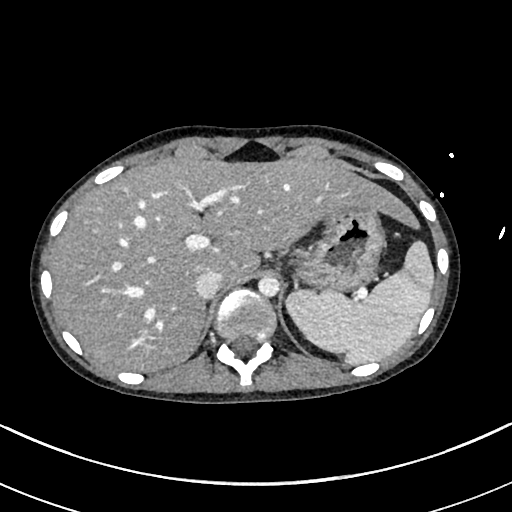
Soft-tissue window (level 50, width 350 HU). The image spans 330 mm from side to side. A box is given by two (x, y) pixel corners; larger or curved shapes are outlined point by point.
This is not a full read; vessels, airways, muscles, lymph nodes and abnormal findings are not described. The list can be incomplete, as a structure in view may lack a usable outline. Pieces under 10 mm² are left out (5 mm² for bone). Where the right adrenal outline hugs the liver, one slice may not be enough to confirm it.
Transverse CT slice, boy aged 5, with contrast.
Outlined structures:
Liver: outline (170, 161) (329, 164) (352, 172) (396, 197) (412, 212) (419, 227) (366, 206) (335, 209) (287, 245) (258, 251) (259, 265) (244, 275) (224, 281) (215, 271) (201, 273) (194, 286) (205, 303) (203, 320) (193, 345) (182, 356) (153, 369) (116, 367) (94, 357) (60, 322) (54, 302) (52, 251) (73, 208) (85, 195) (128, 172)
Vertebral canal: (232, 334)-(257, 355)
Spleen: outline (417, 241) (423, 242) (427, 248) (433, 269) (433, 285) (429, 301) (414, 330) (389, 355) (366, 363) (346, 363) (344, 351) (330, 351) (315, 344) (290, 316) (287, 298) (300, 289) (310, 289) (318, 294) (332, 289) (354, 301) (362, 300) (402, 268) (408, 250)
Stomach: outline (351, 208) (371, 210) (383, 228) (384, 242) (372, 277) (363, 285) (353, 288) (314, 287) (302, 282) (295, 272) (296, 264) (324, 238) (328, 216)
Bone: (41, 271)-(51, 296); outline (62, 212) (66, 212) (67, 216) (61, 229) (55, 235) (53, 235) (50, 231) (50, 227) (54, 219); (62, 332)-(81, 353); outline (115, 166) (120, 166) (122, 169) (117, 175) (102, 183) (96, 182) (95, 179) (98, 174) (104, 170); (118, 372)-(143, 384); outline (265, 343) (268, 343) (271, 347) (271, 354) (266, 360) (260, 363) (252, 371) (250, 376) (251, 382) (247, 385) (242, 385) (240, 383) (240, 374) (233, 366) (221, 361) (217, 356) (218, 350) (224, 344) (233, 353) (233, 357) (235, 359) (240, 360) (244, 364) (246, 364) (256, 356) (257, 351); outline (237, 290) (248, 290) (255, 294) (257, 297) (249, 294) (245, 295) (242, 298) (243, 300) (227, 315) (222, 315) (219, 318) (219, 311) (222, 302) (227, 296); (352, 363)-(378, 376); outline (379, 162) (390, 164) (398, 168) (403, 175) (402, 178) (394, 179) (379, 170) (376, 167) (376, 164); (418, 308)-(433, 333); (420, 201)-(435, 220); (437, 249)-(447, 273)
Body surface (skin): outline (295, 124) (338, 128) (373, 142) (405, 164) (439, 200) (455, 235) (460, 270) (453, 311) (433, 348) (418, 362) (379, 383) (291, 401) (184, 403) (151, 399) (108, 389) (71, 369) (47, 340) (34, 309) (30, 289) (30, 265) (36, 238) (48, 213) (62, 195) (113, 154) (162, 130) (188, 125) (261, 128)